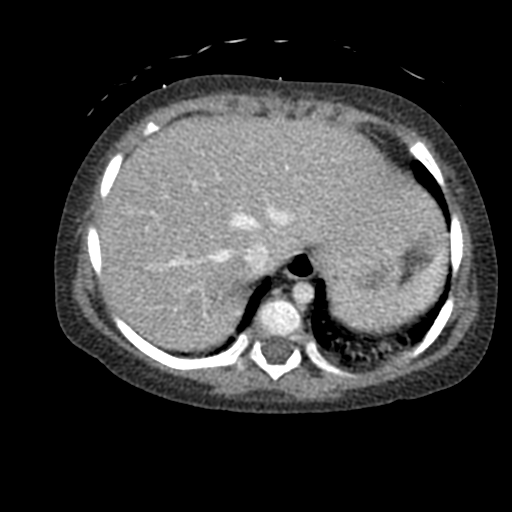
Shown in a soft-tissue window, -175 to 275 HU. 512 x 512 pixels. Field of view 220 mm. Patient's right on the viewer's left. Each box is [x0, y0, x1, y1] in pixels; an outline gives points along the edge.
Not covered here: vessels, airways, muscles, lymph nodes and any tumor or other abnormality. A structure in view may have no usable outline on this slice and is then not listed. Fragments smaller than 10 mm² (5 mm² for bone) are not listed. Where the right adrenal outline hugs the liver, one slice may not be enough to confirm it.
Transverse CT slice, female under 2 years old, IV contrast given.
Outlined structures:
Spinal canal at outline 273,337 285,338 290,345 290,351 287,358 281,362 273,362 269,360 264,352 264,348 267,341. The right lung is at outline 266,277 270,279 270,288 261,299 250,321 246,325 242,326 241,321 248,300 256,285. Left lung at outline 444,292 444,300 431,325 420,339 412,341 406,335 405,328 430,308; outline 415,161 421,163 426,168 439,186 445,202 447,218 436,201 415,179 411,169 411,165. Esophagus at outline 300,249 311,253 315,258 317,264 315,273 305,279 290,277 284,271 284,260 286,256 289,253. Liver: outline 200,116 248,116 316,123 360,134 383,151 434,200 445,225 443,243 432,257 422,253 414,244 380,268 347,276 329,274 324,269 319,247 302,243 282,254 272,266 243,285 235,317 225,336 217,343 195,349 174,349 152,342 119,313 110,296 102,257 105,203 122,166 140,144 177,120. Spleen at outline 446,241 447,261 443,285 434,299 405,323 384,330 360,330 345,323 332,311 326,295 326,278 346,280 353,289 370,293 402,286 416,278 431,263. Stomach: outline 398,263 402,264 403,269 399,282 394,285 378,290 367,290 355,287 351,283 351,278 353,276 359,276 375,272. Bones: [88, 228, 101, 273]; [101, 155, 121, 196]; outline 116,319 122,321 142,339 157,349 170,356 181,359 201,359 216,356 228,350 243,334 246,337 247,343 233,363 213,367 178,369 163,364 139,349 125,336 118,326; outline 256,342 259,343 261,354 265,359 266,363 269,365 284,365 295,350 299,352 299,362 296,366 285,371 274,379 251,357 251,353; outline 277,301 286,302 291,305 299,317 297,326 285,333 279,333 277,330 272,331 272,329 267,324 264,323 262,319 262,311 269,304; outline 310,343 314,344 317,353 329,366 335,368 341,373 328,371 314,362 307,350 307,346; [410, 142, 442, 183]; outline 449,300 451,300 452,309 443,327 436,337 424,349 414,355 414,352 424,341 442,308; [450, 217, 462, 270]. Skin surface at outline 206,74 372,86 412,101 440,124 459,149 477,184 489,220 497,262 493,330 483,356 470,373 434,393 364,409 299,414 240,413 185,405 148,393 115,375 69,339 56,311 54,256 66,196 82,160 107,125 132,102 170,82.